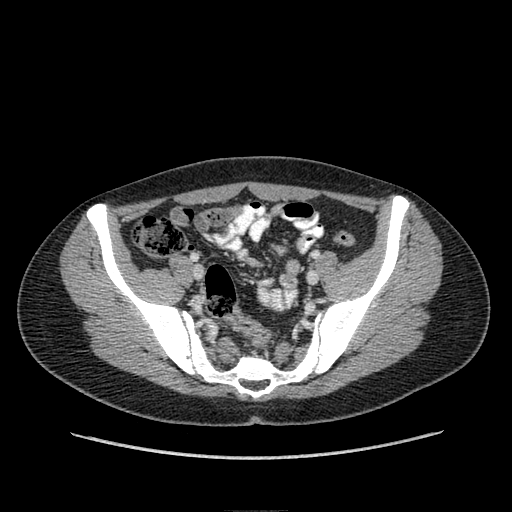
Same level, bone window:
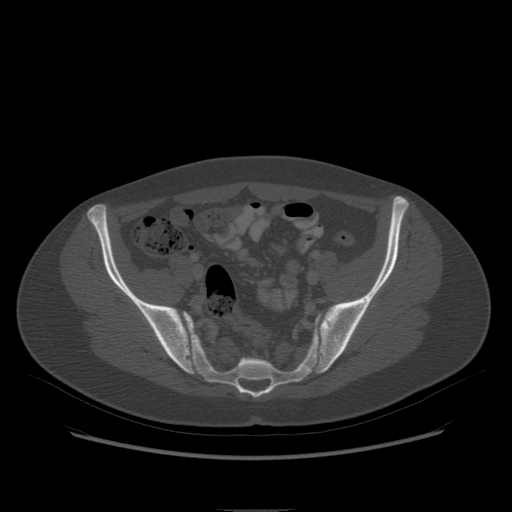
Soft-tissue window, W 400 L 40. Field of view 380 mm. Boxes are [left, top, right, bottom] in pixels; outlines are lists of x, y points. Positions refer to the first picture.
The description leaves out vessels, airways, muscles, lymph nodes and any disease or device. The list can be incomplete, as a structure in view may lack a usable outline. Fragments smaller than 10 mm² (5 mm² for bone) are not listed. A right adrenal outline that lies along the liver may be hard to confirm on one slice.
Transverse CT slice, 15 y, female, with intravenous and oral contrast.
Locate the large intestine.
Outline 181,206 188,207 192,211 191,222 185,231 185,235 195,247 192,251 161,259 146,253 132,241 130,229 138,216 146,213 168,214 174,208; outline 211,261 222,262 230,269 235,278 241,307 264,324 271,332 271,340 266,347 256,347 244,341 218,323 208,312 202,284 204,270; [332, 230, 356, 246].
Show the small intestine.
Outline 250,199 258,200 266,207 289,201 308,202 324,227 321,236 302,257 297,277 297,303 289,310 267,309 258,301 257,281 270,276 275,284 285,264 273,245 257,243 244,233 242,238 247,249 262,260 259,265 250,265 230,250 207,241 194,227 194,220 202,210 228,207.
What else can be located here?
Bones: outline 396,196 408,202 400,228 396,263 370,302 346,348 325,371 318,373 314,366 299,381 281,383 255,398 248,393 240,393 228,383 207,381 195,370 188,373 164,351 142,313 107,274 97,232 87,216 88,210 96,204 105,206 114,261 125,283 140,299 175,308 184,326 186,322 182,312 186,312 191,317 206,359 217,372 228,372 243,357 265,360 281,372 291,372 308,352 318,314 318,328 331,306 358,298 373,285 385,257 391,206 with a hole 241,377 267,377 271,381 265,389 256,392 242,387 238,382
Skin surface: outline 237,156 288,156 316,160 395,184 429,203 465,240 485,278 489,294 489,321 483,341 473,357 437,383 358,417 311,425 242,427 177,425 130,415 72,389 41,366 22,339 16,306 26,268 51,231 75,208 103,192 178,166